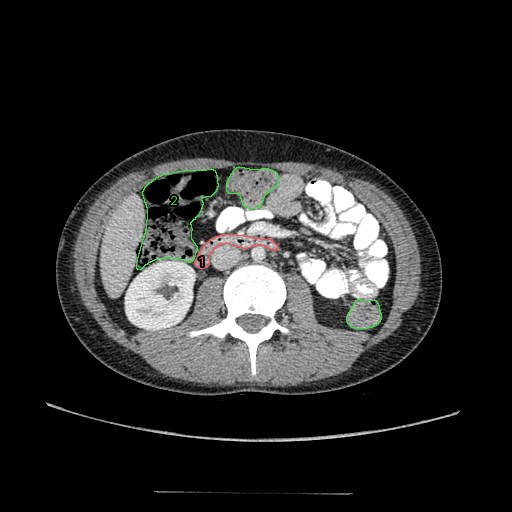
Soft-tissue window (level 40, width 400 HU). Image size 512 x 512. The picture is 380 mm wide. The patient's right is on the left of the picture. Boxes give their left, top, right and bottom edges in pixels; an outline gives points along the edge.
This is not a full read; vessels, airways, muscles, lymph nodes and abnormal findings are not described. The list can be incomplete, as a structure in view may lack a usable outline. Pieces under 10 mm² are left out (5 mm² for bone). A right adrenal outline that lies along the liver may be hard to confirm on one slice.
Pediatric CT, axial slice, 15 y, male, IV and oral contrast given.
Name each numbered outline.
1: duodenum
2: large intestine
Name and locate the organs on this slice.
- Liver: outline (134, 193) (141, 199) (143, 205) (143, 228) (129, 277) (122, 291) (116, 297) (111, 298) (106, 292) (101, 275) (102, 239) (108, 220) (115, 208) (123, 199)
- Duodenum: outline (224, 234) (237, 234) (261, 239) (269, 238) (277, 245) (278, 248) (277, 250) (273, 250) (260, 244) (253, 245) (247, 248) (242, 248) (233, 244) (222, 243) (218, 245) (210, 253) (209, 263) (206, 267) (201, 268) (196, 266) (194, 264) (195, 260) (205, 243) (216, 236)
- Small intestine: outline (286, 173) (336, 184) (348, 190) (369, 214) (379, 218) (379, 237) (388, 247) (389, 276) (375, 296) (330, 299) (308, 283) (300, 271) (295, 258) (298, 252) (324, 260) (332, 268) (348, 269) (358, 260) (352, 246) (354, 239) (350, 236) (344, 241) (334, 239) (290, 217) (260, 219) (229, 231) (216, 229) (216, 217) (227, 206) (238, 205) (248, 211) (260, 209)
- Large intestine: outline (206, 169) (215, 170) (218, 186) (211, 196) (201, 199) (201, 211) (190, 223) (191, 238) (197, 246) (193, 260) (188, 262) (171, 257) (159, 258) (137, 269) (136, 261) (147, 219) (147, 208) (142, 195) (144, 187) (162, 174); outline (236, 167) (250, 169) (268, 168) (277, 173) (278, 180) (276, 186) (264, 196) (261, 204) (258, 207) (245, 207) (237, 193) (228, 193) (226, 191) (227, 180); outline (357, 299) (374, 299) (377, 301) (381, 313) (381, 319) (376, 325) (367, 328) (354, 328) (347, 323) (346, 316) (355, 300)
- Right kidney: outline (168, 260) (183, 262) (194, 270) (192, 302) (182, 319) (175, 325) (160, 330) (142, 329) (132, 323) (126, 315) (124, 308) (126, 291) (132, 280) (145, 268) (156, 262)
- Skeleton: outline (254, 265) (268, 268) (281, 278) (285, 287) (285, 299) (272, 317) (287, 331) (275, 329) (268, 339) (258, 344) (253, 374) (249, 350) (243, 340) (229, 332) (223, 337) (212, 333) (197, 335) (190, 333) (218, 324) (227, 317) (228, 309) (223, 297) (227, 279) (236, 270) with a hole (247, 312) (260, 313) (272, 319) (257, 333) (247, 333) (234, 320)
- Outer skin contour: outline (210, 130) (275, 132) (333, 146) (376, 167) (412, 200) (435, 238) (441, 264) (441, 293) (431, 325) (406, 357) (371, 379) (325, 393) (180, 395) (120, 375) (82, 344) (64, 314) (56, 284) (58, 245) (72, 210) (100, 177) (123, 160) (166, 140)